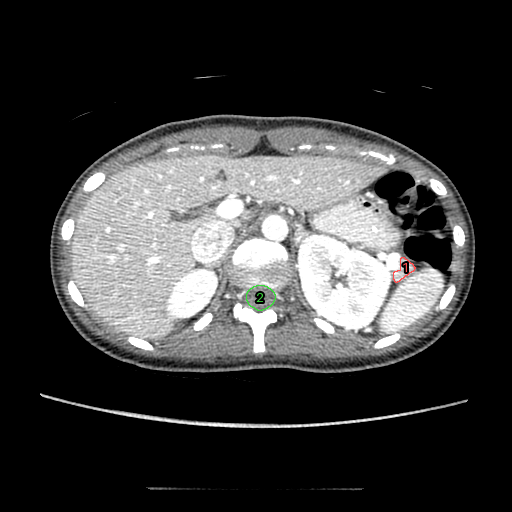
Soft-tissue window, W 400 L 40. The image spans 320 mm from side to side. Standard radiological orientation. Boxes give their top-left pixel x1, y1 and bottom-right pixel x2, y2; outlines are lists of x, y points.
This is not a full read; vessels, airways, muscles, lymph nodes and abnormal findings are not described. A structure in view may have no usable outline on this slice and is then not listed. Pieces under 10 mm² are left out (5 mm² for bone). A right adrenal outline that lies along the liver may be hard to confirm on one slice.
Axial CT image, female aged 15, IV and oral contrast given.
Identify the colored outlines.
1: pancreas
2: spinal canal
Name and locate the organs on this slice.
Spinal canal at x1=246 y1=285 x2=275 y2=310. Liver at outline [202, 155, 234, 159, 323, 155, 380, 164, 388, 170, 370, 185, 308, 212, 247, 195, 245, 207, 257, 211, 245, 224, 236, 227, 224, 221, 211, 220, 202, 223, 192, 233, 189, 253, 196, 265, 174, 280, 164, 304, 173, 330, 159, 340, 120, 331, 90, 309, 72, 279, 70, 243, 75, 222, 88, 199, 121, 169, 160, 159]. The spleen is at outline [424, 267, 438, 270, 444, 278, 444, 285, 437, 301, 420, 319, 411, 325, 392, 334, 381, 334, 378, 331, 377, 323, 393, 291, 406, 278]. Stomach: outline [359, 194, 370, 197, 399, 226, 402, 242, 398, 249, 374, 250, 361, 247, 330, 234, 314, 231, 309, 226, 310, 212, 333, 206]. The pancreas is at outline [401, 257, 407, 259, 413, 264, 415, 268, 413, 271, 399, 281, 395, 282, 393, 279, 393, 272, 400, 269]. The large intestine is at outline [395, 167, 417, 176, 443, 205, 452, 240, 452, 267, 449, 275, 439, 267, 415, 263, 404, 255, 403, 225, 370, 190]. Right kidney: x1=166 y1=269 x2=217 y2=318. Left kidney: outline [315, 234, 333, 238, 352, 250, 375, 258, 388, 268, 391, 280, 387, 293, 365, 326, 349, 328, 338, 325, 320, 314, 307, 300, 300, 279, 298, 248, 303, 239]. Bones: x1=62 y1=220 x2=73 y2=239; x1=68 y1=282 x2=83 y2=305; x1=84 y1=172 x2=104 y2=191; x1=129 y1=337 x2=151 y2=349; x1=194 y1=314 x2=211 y2=329; x1=233 y1=239 x2=287 y2=269; outline [237, 304, 243, 307, 250, 308, 257, 313, 261, 313, 266, 310, 272, 310, 275, 313, 275, 320, 269, 323, 265, 328, 263, 336, 264, 349, 262, 351, 254, 350, 254, 335, 251, 326, 247, 322, 241, 321, 234, 315, 234, 307]; x1=252 y1=278 x2=258 y2=283; x1=315 y1=318 x2=333 y2=333; x1=370 y1=152 x2=393 y2=163; x1=375 y1=334 x2=399 y2=347; x1=430 y1=179 x2=445 y2=195; x1=439 y1=286 x2=455 y2=308; x1=454 y1=226 x2=464 y2=245. Skin surface at outline [216, 114, 307, 116, 346, 122, 387, 136, 435, 165, 459, 193, 471, 220, 475, 241, 469, 291, 459, 312, 443, 333, 406, 359, 347, 373, 312, 373, 295, 369, 211, 373, 158, 371, 118, 361, 87, 341, 66, 316, 52, 282, 50, 239, 64, 198, 90, 165, 123, 142, 162, 124].